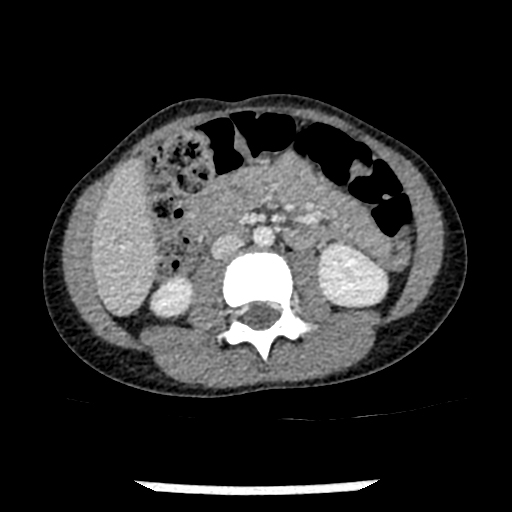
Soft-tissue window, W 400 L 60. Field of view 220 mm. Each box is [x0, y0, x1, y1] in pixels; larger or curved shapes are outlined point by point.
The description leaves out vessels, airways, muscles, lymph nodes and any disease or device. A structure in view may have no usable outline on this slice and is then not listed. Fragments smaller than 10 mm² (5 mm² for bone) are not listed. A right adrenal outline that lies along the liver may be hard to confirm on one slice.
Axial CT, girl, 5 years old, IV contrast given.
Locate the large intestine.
Outline 239,110 279,112 316,120 371,147 397,175 411,203 411,260 407,267 397,273 389,269 390,241 378,229 361,201 331,181 304,155 287,149 266,154 229,171 187,199 184,214 188,227 201,249 211,256 201,261 191,274 173,275 157,282 154,279 154,236 140,153 188,128.
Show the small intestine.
Outline 284,151 293,151 305,158 333,185 367,209 376,229 388,241 387,267 382,267 358,247 340,238 325,240 309,252 290,248 282,235 283,226 309,227 328,217 328,213 314,202 297,205 272,196 245,212 239,220 212,224 200,240 193,234 186,204 196,193 227,174.
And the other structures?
Liver: outline 134,159 139,164 151,231 153,270 140,304 129,313 116,314 106,308 94,282 92,236 110,185 123,166
Right kidney: [150, 277, 193, 317]
Duodenum: outline 222,223 241,224 248,229 248,232 246,234 237,232 224,233 215,239 207,250 204,250 202,248 202,242 207,231 214,225
Left kidney: outline 333,243 345,244 357,250 385,272 388,278 388,288 380,302 365,307 349,307 337,305 324,295 318,284 318,265 324,249
Bones: outline 256,252 275,254 285,262 291,276 290,309 307,327 294,338 276,336 265,356 251,342 231,343 224,335 235,322 254,330 264,330 271,327 281,316 282,309 268,300 253,300 232,306 224,297 224,277 228,266 239,256
Skin surface: outline 280,95 322,102 387,134 414,151 439,178 459,216 466,247 463,285 446,318 422,344 395,363 356,379 313,387 223,397 180,397 126,385 88,365 73,352 56,329 43,288 48,236 70,191 130,132 170,105 198,99 239,105